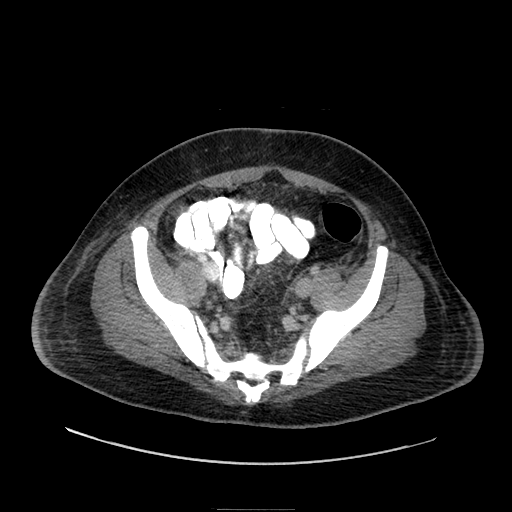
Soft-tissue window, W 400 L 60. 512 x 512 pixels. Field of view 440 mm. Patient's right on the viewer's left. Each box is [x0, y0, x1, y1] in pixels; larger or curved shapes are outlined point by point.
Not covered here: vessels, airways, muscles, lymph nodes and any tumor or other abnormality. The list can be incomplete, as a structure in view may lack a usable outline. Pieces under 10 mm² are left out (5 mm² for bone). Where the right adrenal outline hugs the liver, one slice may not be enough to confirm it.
Axial CT, boy aged 15, with intravenous and oral contrast.
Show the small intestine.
Outline 213,196 253,199 310,219 315,228 313,236 307,239 307,255 297,260 282,253 269,263 254,267 244,277 240,293 233,298 227,297 220,286 215,260 204,252 184,247 172,236 176,218 188,205.
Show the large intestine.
At [318, 201, 363, 244].
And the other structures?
Bones: outline 139,226 144,227 148,233 148,263 157,288 165,298 184,305 200,319 224,362 242,360 250,353 265,364 283,365 293,356 298,341 301,338 305,340 306,354 294,384 282,384 282,371 272,370 263,377 269,386 257,401 248,402 237,381 254,387 261,384 263,379 247,377 241,371 232,370 225,380 216,380 205,366 195,364 182,351 138,288 131,236; outline 379,246 387,249 387,257 380,292 375,305 322,361 306,371 305,368 308,364 311,349 308,339 316,319 326,310 342,311 357,301 371,277
Skin surface: outline 237,127 303,130 331,136 367,155 403,189 421,216 445,272 479,320 483,356 477,373 470,381 426,401 365,419 325,427 280,429 214,423 136,407 62,377 42,363 31,335 36,300 52,272 107,196 135,170 169,148 207,132